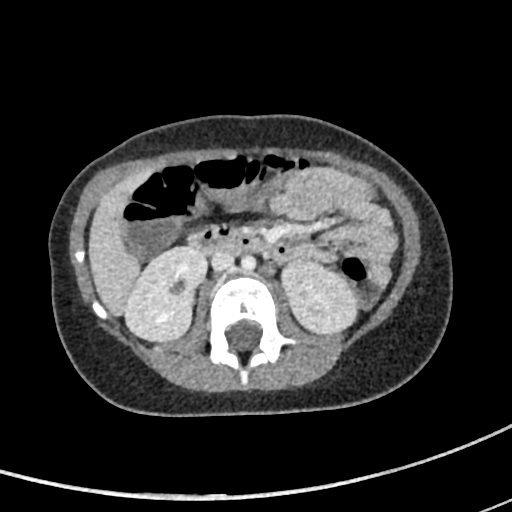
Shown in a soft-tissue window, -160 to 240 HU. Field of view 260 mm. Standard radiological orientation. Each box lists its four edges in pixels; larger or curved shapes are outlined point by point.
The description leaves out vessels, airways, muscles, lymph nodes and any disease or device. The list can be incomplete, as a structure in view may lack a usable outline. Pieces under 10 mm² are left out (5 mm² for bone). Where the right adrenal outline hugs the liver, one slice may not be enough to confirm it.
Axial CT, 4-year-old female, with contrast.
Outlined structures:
Liver: outline (153, 167) (155, 170) (131, 192) (121, 211) (122, 246) (137, 264) (138, 272) (122, 312) (115, 315) (102, 301) (92, 274) (89, 244) (94, 215) (102, 199) (116, 185)
Large intestine: outline (237, 153) (301, 157) (310, 165) (228, 193) (210, 214) (188, 222) (167, 248) (144, 264) (126, 250) (122, 231) (123, 211) (139, 186) (167, 166); outline (349, 256) (355, 256) (359, 259) (367, 274) (381, 288) (379, 299) (376, 304) (369, 310) (363, 310) (357, 307) (356, 299) (350, 286) (338, 271) (341, 259)
Right kidney: outline (184, 246) (198, 250) (206, 260) (206, 272) (202, 281) (193, 291) (186, 286) (181, 289) (192, 308) (187, 330) (180, 337) (166, 341) (152, 341) (135, 335) (126, 323) (125, 308) (138, 278) (156, 257) (172, 248)
Duodenum: outline (211, 225) (226, 226) (252, 234) (266, 243) (283, 242) (291, 246) (300, 245) (309, 251) (310, 257) (295, 259) (281, 264) (275, 261) (268, 252) (222, 251) (208, 255) (188, 243) (187, 237)
Small intestine: outline (316, 165) (355, 174) (376, 188) (379, 204) (391, 215) (398, 239) (398, 246) (388, 260) (392, 274) (385, 289) (368, 273) (357, 255) (343, 253) (349, 248) (365, 246) (367, 244) (363, 241) (338, 238) (329, 240) (326, 245) (318, 245) (319, 250) (338, 257) (336, 261) (324, 264) (312, 259) (311, 252) (304, 245) (280, 239) (286, 235) (309, 234) (314, 240) (339, 226) (357, 227) (362, 222) (360, 219) (337, 209) (327, 209) (309, 220) (283, 218) (285, 224) (281, 226) (249, 227) (244, 225) (248, 221) (278, 217) (255, 210) (226, 212) (220, 205) (225, 197) (242, 188)
Spinal canal: left=228, top=323, right=259, bottom=350
Left kidney: outline (298, 260) (313, 261) (335, 273) (345, 282) (355, 304) (355, 317) (345, 329) (337, 333) (318, 334) (308, 330) (297, 320) (284, 291) (281, 275) (286, 265)
Skeleton: left=76, top=252, right=83, bottom=261; left=93, top=303, right=105, bottom=317; outline (246, 278) (257, 280) (267, 288) (275, 308) (277, 330) (284, 338) (294, 342) (283, 343) (273, 362) (268, 360) (252, 366) (250, 364) (252, 358) (263, 352) (259, 346) (263, 329) (259, 322) (243, 317) (227, 325) (224, 330) (228, 346) (226, 350) (237, 359) (237, 367) (221, 362) (214, 363) (210, 357) (212, 302) (218, 291) (227, 283); left=241, top=371, right=246, bottom=383
Outer skin contour: outline (214, 114) (297, 114) (331, 122) (383, 149) (403, 165) (430, 196) (441, 216) (449, 242) (453, 277) (451, 309) (433, 355) (403, 385) (377, 399) (340, 409) (272, 415) (163, 417) (135, 413) (110, 403) (77, 372) (60, 341) (52, 309) (48, 239) (52, 218) (63, 193) (84, 167) (128, 138) (163, 124)